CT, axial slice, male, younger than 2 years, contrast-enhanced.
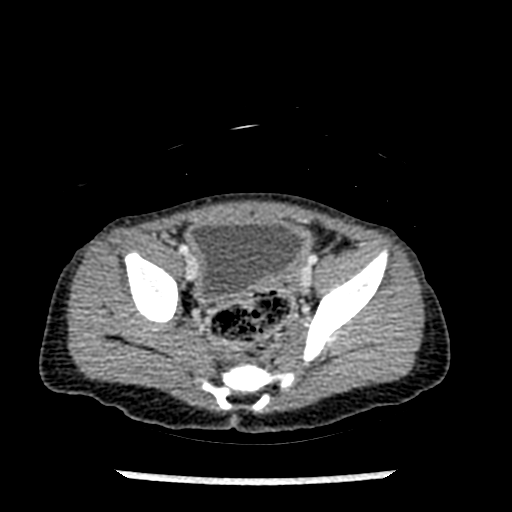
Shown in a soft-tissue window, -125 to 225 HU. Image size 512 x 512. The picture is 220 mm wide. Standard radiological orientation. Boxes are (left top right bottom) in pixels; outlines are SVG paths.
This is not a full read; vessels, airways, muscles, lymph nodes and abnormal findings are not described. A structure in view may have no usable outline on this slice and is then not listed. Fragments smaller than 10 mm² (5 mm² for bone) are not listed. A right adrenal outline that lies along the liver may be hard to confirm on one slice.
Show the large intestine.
Outline M264 288H279L293 294L295 311L289 321L252 349L226 350L211 346L204 334V321L210 308Z.
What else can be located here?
- Urinary bladder: outline M211 218L274 219L298 224L310 233L309 252L286 274L267 285L217 303L202 304L194 295L199 266L184 232L191 224Z
- Bones: (125 252 178 322); (203 383 230 409); outline M247 365L255 366L265 371L270 376L292 374L293 379L289 385L283 387L281 384L282 380L279 377H274L267 383L254 390L234 389L226 385L223 380L224 374L228 373L237 367Z; (253 395 269 410); outline M384 251L387 255L386 263L373 295L355 315L326 338L318 354L307 361L305 360L304 350L309 325L323 297L358 274Z
- Skin surface: outline M238 192L283 193L308 198L383 226L399 236L417 257L443 312L450 356L442 378L430 389L403 403L368 411L324 427L281 434L159 427L136 421L90 399L51 388L40 371V347L56 282L72 256L101 229L120 218L205 196Z